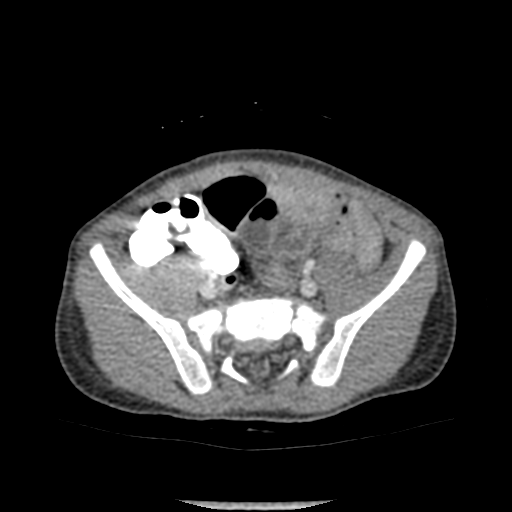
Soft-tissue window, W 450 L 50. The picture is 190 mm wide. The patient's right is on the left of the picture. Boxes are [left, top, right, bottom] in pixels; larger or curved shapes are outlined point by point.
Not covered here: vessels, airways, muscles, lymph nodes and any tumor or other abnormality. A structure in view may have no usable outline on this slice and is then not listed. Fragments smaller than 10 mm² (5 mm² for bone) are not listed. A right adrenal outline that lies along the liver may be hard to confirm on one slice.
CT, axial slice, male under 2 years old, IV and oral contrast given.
Anatomy:
Small intestine: outline 276,179 330,186 363,201 374,213 383,234 380,265 363,274 350,253 319,251 305,259 292,286 272,288 259,282 243,259 236,281 227,287 205,257 183,246 178,246 150,266 140,266 131,258 128,244 133,227 143,211 156,200 192,192 210,222 227,236 235,237 250,213 270,196 270,186. The large intestine is at outline 237,173 258,176 266,183 268,193 250,209 238,231 232,236 217,226 208,216 200,198 200,192 210,183. Bones: outline 96,244 101,245 118,276 136,296 162,316 179,323 188,344 198,353 205,366 211,382 211,387 207,391 194,393 189,389 159,334 110,287 90,255 90,250; outline 210,309 219,310 222,315 222,319 221,327 213,334 210,340 210,349 206,350 201,344 197,333 188,326 187,322 191,316 196,316; [222, 357, 245, 381]; outline 275,298 291,302 292,319 297,316 296,311 301,305 309,307 323,317 315,333 315,345 311,350 306,350 301,337 291,330 278,339 268,340 256,337 243,341 224,328 227,307 240,301; outline 413,240 418,241 424,247 425,252 422,258 399,288 360,326 349,345 339,375 333,384 328,386 315,384 311,375 319,355 334,335 337,320 363,307 390,283. Skin surface: outline 242,149 292,151 327,162 404,200 433,223 443,241 449,264 456,325 447,362 431,382 414,391 379,399 326,419 274,424 196,421 122,411 90,398 70,380 56,349 55,319 68,251 76,233 108,205 157,173 202,155.